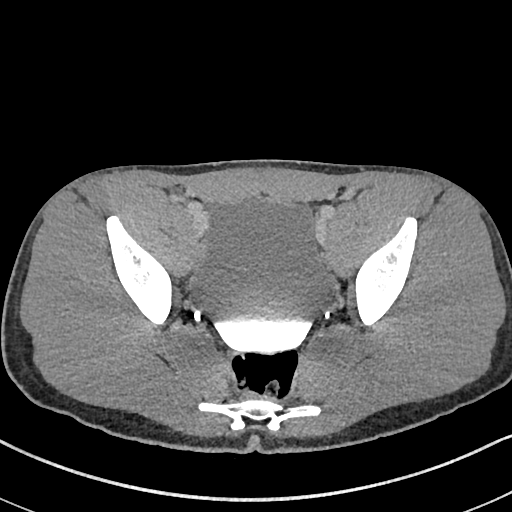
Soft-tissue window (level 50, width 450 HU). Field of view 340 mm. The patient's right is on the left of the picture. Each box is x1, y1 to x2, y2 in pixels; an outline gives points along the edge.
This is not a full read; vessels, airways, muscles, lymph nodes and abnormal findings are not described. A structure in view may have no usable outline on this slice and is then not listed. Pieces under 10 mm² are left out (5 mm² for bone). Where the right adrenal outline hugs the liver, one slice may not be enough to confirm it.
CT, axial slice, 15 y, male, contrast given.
Structures:
- Urinary bladder: outline [230, 199, 294, 202, 305, 206, 312, 214, 317, 252, 335, 283, 337, 295, 331, 306, 313, 321, 303, 340, 293, 348, 233, 349, 222, 340, 211, 320, 189, 299, 188, 284, 204, 249, 209, 209]; 75.9 cm²
- Rectum: outline [292, 349, 296, 349, 298, 352, 299, 368, 294, 389, 287, 400, 277, 402, 269, 399, 249, 398, 234, 390, 228, 377, 228, 366, 232, 353, 280, 352]; 14.0 cm²
- Bones: outline [113, 215, 117, 216, 128, 234, 163, 267, 169, 276, 171, 304, 166, 318, 160, 324, 155, 324, 142, 313, 117, 275, 106, 229, 106, 221]; outline [247, 400, 270, 401, 280, 405, 283, 410, 310, 405, 318, 407, 320, 411, 317, 415, 289, 417, 282, 420, 276, 430, 271, 430, 267, 426, 272, 419, 269, 416, 261, 419, 254, 419, 243, 414, 240, 417, 244, 426, 241, 429, 235, 430, 231, 427, 231, 424, 234, 421, 233, 418, 219, 412, 202, 411, 198, 407, 201, 403, 225, 405, 240, 403]; outline [407, 217, 415, 219, 417, 232, 404, 284, 385, 313, 372, 324, 366, 325, 357, 307, 355, 291, 357, 274, 363, 263, 399, 231]
- Skin surface: outline [224, 160, 306, 160, 401, 166, 441, 176, 472, 195, 491, 217, 510, 255, 511, 381, 474, 403, 407, 431, 327, 451, 282, 452, 268, 456, 259, 453, 197, 453, 128, 441, 87, 427, 31, 401, 1, 364, 0, 318, 1, 301, 20, 245, 42, 206, 65, 185, 97, 170, 135, 164, 199, 164]